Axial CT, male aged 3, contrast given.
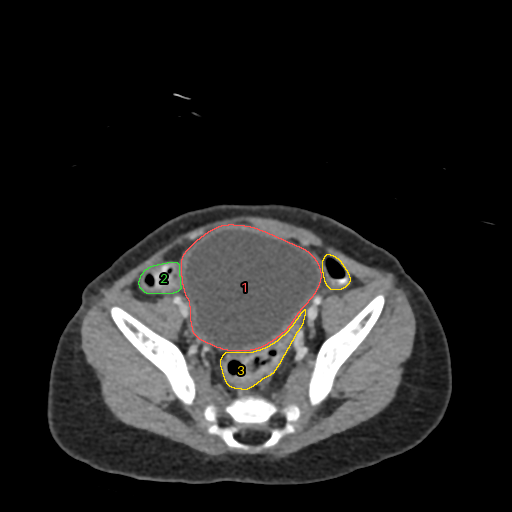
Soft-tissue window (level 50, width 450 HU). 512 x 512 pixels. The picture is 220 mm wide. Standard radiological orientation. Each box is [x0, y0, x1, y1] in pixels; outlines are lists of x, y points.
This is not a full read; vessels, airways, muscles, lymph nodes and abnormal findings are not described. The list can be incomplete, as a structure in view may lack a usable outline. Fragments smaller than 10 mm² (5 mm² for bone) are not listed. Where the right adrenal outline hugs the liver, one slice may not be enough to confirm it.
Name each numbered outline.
1: urinary bladder
2: small intestine
3: large intestine
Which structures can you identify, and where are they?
Small intestine: [138, 262, 181, 293]
Urinary bladder: outline 228,224 254,227 305,249 315,258 321,272 315,293 287,329 267,344 250,350 222,349 199,339 192,331 189,301 182,284 181,259 185,251 208,231
Large intestine: outline 304,309 303,323 273,373 247,389 234,388 226,383 220,366 220,359 225,352 252,352 268,346 289,329; [322, 254, 350, 289]
Skeleton: outline 114,307 120,308 154,333 172,343 179,350 194,384 194,396 190,403 186,403 175,393 167,376 124,335 112,317 111,310; [205, 406, 214, 421]; outline 214,425 221,431 233,430 231,433 232,438 244,447 230,446 219,433 210,432 210,427; [226, 398, 275, 422]; [265, 431, 282, 446]; [287, 406, 299, 420]; outline 379,295 383,297 384,301 375,323 338,368 327,394 313,404 309,395 309,388 322,345
Outer skin contour: outline 217,204 282,204 311,210 347,226 397,260 430,301 449,349 449,400 440,421 423,440 400,454 332,479 287,485 240,482 184,484 133,479 95,469 60,447 47,418 49,377 60,337 85,290 117,258 163,223 185,212